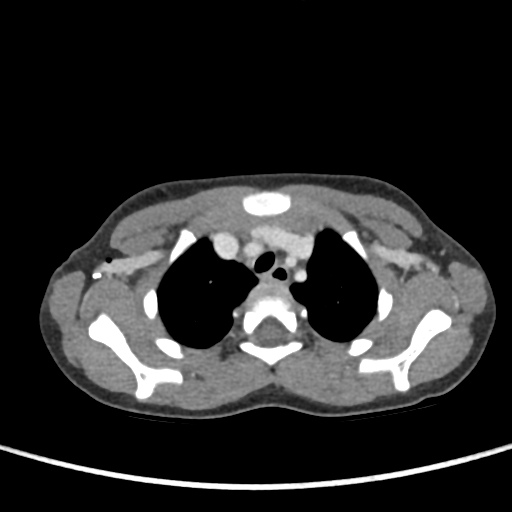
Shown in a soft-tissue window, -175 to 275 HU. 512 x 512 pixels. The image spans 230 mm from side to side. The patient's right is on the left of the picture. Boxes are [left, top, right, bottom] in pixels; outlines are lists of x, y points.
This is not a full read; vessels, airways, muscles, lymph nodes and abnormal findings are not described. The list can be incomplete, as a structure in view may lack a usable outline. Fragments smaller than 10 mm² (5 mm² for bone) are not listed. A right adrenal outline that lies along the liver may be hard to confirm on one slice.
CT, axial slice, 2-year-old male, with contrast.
Structures:
| Label | Position |
|---|---|
| Right lung | outline 201,240 210,244 220,260 233,261 247,270 253,284 231,310 231,325 225,334 211,345 194,347 182,343 168,330 160,313 158,290 173,264 |
| Spinal canal | outline 269,319 277,320 283,327 283,339 279,344 275,346 265,345 262,342 259,334 259,330 262,323 |
| Esophagus | [261, 265, 289, 282] |
| Left lung | outline 326,230 336,234 362,260 376,289 375,309 371,318 358,333 343,341 321,334 310,322 307,307 294,296 291,289 308,279 308,264 316,241 |
| Bones | outline 102,314 106,315 118,328 129,349 140,363 154,369 168,368 177,370 181,374 181,382 159,382 154,386 150,395 145,398 137,397 135,392 138,383 132,369 109,346 91,338 89,335 88,329 90,325; [143, 290, 156, 318]; [156, 338, 182, 358]; [170, 230, 195, 261]; outline 247,342 250,342 260,348 274,348 278,346 286,346 291,342 297,342 301,344 301,346 294,352 289,353 270,364 261,358 243,350 240,346 241,344; outline 262,193 279,193 288,196 290,205 286,210 275,214 256,215 248,212 244,208 243,200 248,196; outline 267,297 280,298 288,305 287,309 293,312 295,315 296,327 294,331 290,331 280,320 271,314 266,315 250,333 248,333 244,329 243,324 246,313 251,311 254,305 259,300; [343, 231, 365, 257]; [349, 339, 371, 355]; outline 431,310 443,312 450,318 451,323 448,328 434,335 410,363 407,369 407,380 409,384 407,389 399,390 396,388 393,374 389,370 372,372 361,372 359,370 359,365 363,359 378,360 393,358 407,349 418,324; [378, 289, 392, 320] |
| Skin surface | outline 280,172 350,174 386,182 410,197 473,256 491,287 495,315 481,356 458,384 441,395 409,407 363,415 322,417 268,408 224,418 178,419 141,415 108,406 86,394 62,372 48,350 40,328 44,293 57,268 118,206 136,193 164,182 |